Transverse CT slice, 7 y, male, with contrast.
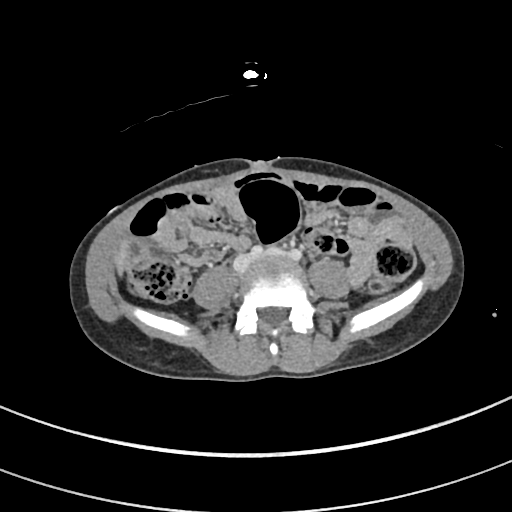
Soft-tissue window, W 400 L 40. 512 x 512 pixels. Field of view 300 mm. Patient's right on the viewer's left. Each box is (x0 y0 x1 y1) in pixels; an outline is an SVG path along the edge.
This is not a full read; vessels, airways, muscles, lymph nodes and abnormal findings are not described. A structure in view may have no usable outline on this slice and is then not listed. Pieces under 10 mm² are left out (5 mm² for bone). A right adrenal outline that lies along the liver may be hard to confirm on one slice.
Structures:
The liver is at (117 238 126 275). The small bowel is at outline M256 171L277 172L319 184L367 187L393 204L405 222L411 246L391 239L377 245L371 253L370 275L358 288H353L346 270L352 254L349 240L354 235L348 231L347 223L355 215L336 206L334 213L324 221L305 225L304 218L312 209L304 204L296 189L279 179L257 177L241 184L235 193L245 221L235 220L225 206L220 209L224 217L218 223L198 218L191 221L199 228L244 235L252 243L248 249L239 251L223 242L198 244L191 240L182 251L176 252L166 251L158 245L149 249V255L124 269L128 225L148 200L174 191H206Z; outline M208 249L222 251V258L217 261L208 260L202 265L195 267L183 262L177 255L188 254L194 257H198L205 250Z. The large bowel is at outline M152 256L168 258L180 269L183 266L189 268L192 284L186 300H178L165 304L136 295L128 290L126 286L128 272L136 264Z; outline M262 178L278 180L289 185L296 192L301 207L300 227L273 245H262L258 242L253 223L243 213L237 196L239 188L244 184Z; outline M309 226H320L334 234L345 237L349 245V250L345 255L340 256L323 254L308 248L301 239V233L304 228Z; outline M386 243H397L410 248L415 255L416 266L406 277L401 281L396 282L389 291L384 293H372L368 289V282L375 276L373 268V252L376 248Z. Bone: outline M138 310H142L155 316L177 322L184 326L186 330L182 335H178L153 327L141 320L136 315V311Z; outline M284 278L297 281L303 289L305 297L313 309L311 326L304 332L297 331L292 326L290 320L291 308L289 306L266 305L256 309L257 320L255 331L252 333H241L236 327V321L244 298L260 281H265L274 286Z; (270 344 277 353); outline M418 282L421 284V288L417 295L408 304L372 325L357 330L352 329V320L355 316L395 298Z. Body surface (skin) at outline M283 157L312 158L351 168L410 194L448 222L461 246L463 282L454 308L434 332L413 347L368 365L314 377H269L249 381L177 379L149 374L111 357L89 339L72 307L70 267L83 238L109 211L199 164L229 158L264 161Z.